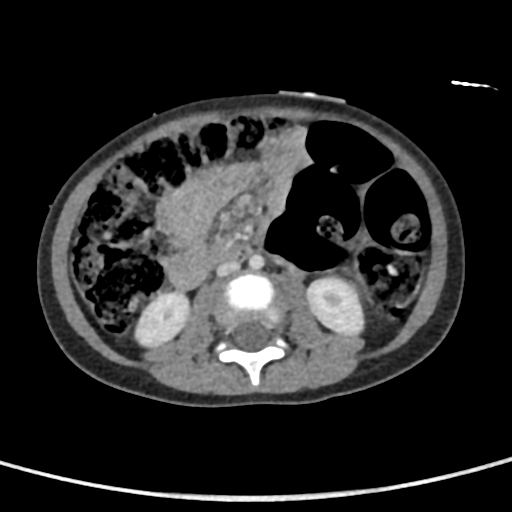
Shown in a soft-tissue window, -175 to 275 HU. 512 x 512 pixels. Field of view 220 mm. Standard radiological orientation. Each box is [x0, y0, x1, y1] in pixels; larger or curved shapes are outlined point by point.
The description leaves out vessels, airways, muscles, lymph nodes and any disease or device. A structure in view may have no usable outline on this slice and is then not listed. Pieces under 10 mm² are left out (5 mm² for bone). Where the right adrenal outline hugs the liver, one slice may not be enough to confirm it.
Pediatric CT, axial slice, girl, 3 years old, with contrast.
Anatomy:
[{"structure": "large intestine", "location": ["outline 248,112 263,116 281,115 289,119 289,124 269,136 258,150 240,162 199,167 186,183 159,198 156,205 157,228 171,243 170,253 161,259 166,282 151,297 139,300 131,327 125,333 112,335 106,332 84,302 70,266 80,214 94,187 120,158 156,136", "outline 319,119 351,122 382,141 393,151 395,161 417,180 425,195 431,218 431,238 424,253 424,269 415,298 398,320 381,316 368,304 349,264 320,273 306,273 264,250 263,235 267,224 282,210 292,176 309,162 304,146 306,130"], "area": "73.1 cm²"},
{"structure": "right kidney", "location": ["outline 168,292 180,293 187,297 190,304 190,313 187,321 170,340 152,347 139,345 134,338 134,334 141,313 156,296"], "area": "4.1 cm²"},
{"structure": "small intestine", "location": ["outline 292,125 304,128 302,144 307,162 290,176 281,209 267,221 261,236 255,237 256,226 267,209 258,195 270,186 270,182 261,178 252,187 235,195 213,218 207,246 211,247 227,234 232,234 239,245 219,253 213,267 196,287 177,289 170,283 163,261 177,249 158,225 161,199 168,192 185,186 200,169 255,160 271,137"], "area": "18.1 cm²"},
{"structure": "duodenum", "location": ["[216, 240, 261, 261]"]},
{"structure": "left kidney", "location": ["outline 327,277 343,280 354,289 363,314 363,327 360,332 353,335 336,332 319,320 310,308 306,297 309,285 317,279"], "area": "4.6 cm²"},
{"structure": "bones", "location": ["outline 269,346 281,348 284,354 279,358 267,361 260,368 259,381 256,385 252,383 250,374 241,364 236,361 222,361 219,357 219,355 223,351 231,349 236,349 248,353 255,353", "outline 247,274 261,276 267,279 270,283 273,293 270,301 265,308 240,309 233,306 229,302 229,297 227,295 229,284 233,280"]},
{"structure": "skin surface", "location": ["outline 256,92 309,96 332,104 347,102 384,120 428,155 449,186 463,229 463,292 449,330 427,357 378,385 297,405 190,407 135,395 91,377 74,364 57,343 39,297 39,242 54,199 91,154 141,120 194,100"]}]